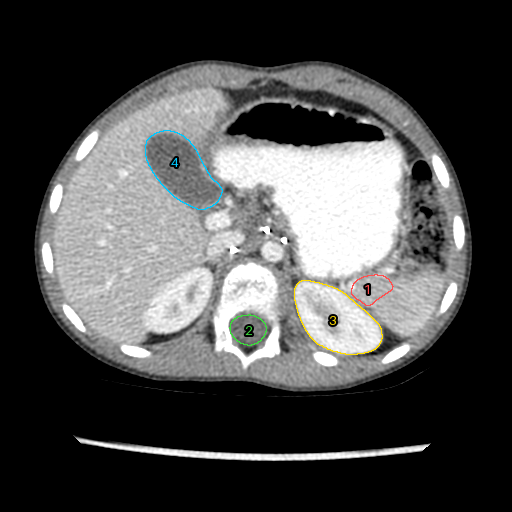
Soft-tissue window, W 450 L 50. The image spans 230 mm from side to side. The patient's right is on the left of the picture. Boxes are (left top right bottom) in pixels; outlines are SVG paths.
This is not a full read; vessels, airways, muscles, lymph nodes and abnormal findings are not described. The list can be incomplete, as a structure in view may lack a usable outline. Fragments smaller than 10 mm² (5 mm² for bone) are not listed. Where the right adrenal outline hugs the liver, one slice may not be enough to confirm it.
Transverse CT slice, 6-year-old boy, with intravenous and oral contrast.
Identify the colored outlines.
1: pancreas
2: spinal canal
3: left kidney
4: gallbladder
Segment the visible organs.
Liver: outline M205 87L218 88L224 94L228 108L201 145L172 128L157 129L142 143L143 159L156 183L175 201L198 213L208 233L201 260L176 273L151 292L139 320L147 336L144 340L136 343L114 341L94 329L78 313L60 283L55 257V228L62 200L81 165L118 124L154 102Z. Right kidney at outline M196 267H205L213 275L211 294L201 313L192 322L177 331L153 333L146 330L142 324V317L155 293L176 276Z. The gallbladder is at outline M163 130L183 135L194 146L210 176L222 189L215 204L205 209L192 207L174 197L156 178L146 160L145 144L151 135Z. Right adrenal gland at (204 256 218 265). The stomach is at outline M265 97L296 99L360 114L382 123L401 142L406 157L401 228L395 248L381 263L341 280L306 277L294 260L284 219L268 195L260 188L244 190L231 187L214 174L209 156L219 126L236 109Z. Spinal canal at (229 314 266 345). The left adrenal gland is at (292 265 302 278). The left kidney is at outline M301 280L326 284L345 293L379 324L382 334L379 345L368 352L345 354L317 344L305 330L297 312L294 288Z. Pancreas at (351 274 393 305). Spleen: outline M430 268L440 271L444 278L439 300L429 317L415 334L409 337H400L386 326L372 309L376 304Z. Large intestine at outline M417 156L427 161L436 179L449 224L451 256L446 267L429 265L410 277H402L395 270V260L405 228L409 165Z. Bones: (42 242 53 273); (49 184 62 212); (63 304 85 331); (75 131 98 160); (121 344 150 357); outline M249 262L268 269L275 278L277 293L271 308L275 314V321L255 309L239 311L228 321L231 342L247 357L265 345L275 323L279 330L277 340L279 352L272 357L257 358L244 367L235 354L223 349L216 350L214 316L220 304L224 279L232 269Z; (313 351 337 366); (382 344 409 363); (432 154 449 187); (440 282 457 313); (453 216 464 249). The skin surface is at outline M200 60L259 66L324 61L345 66L395 92L429 127L447 156L463 194L471 234V265L467 288L455 316L417 359L381 378L336 391H286L241 382L158 381L126 373L100 361L73 341L56 322L39 286L34 255L38 213L56 168L84 128L124 93L163 70Z.